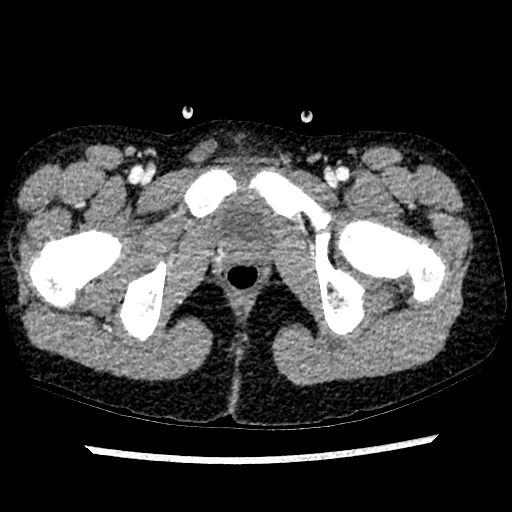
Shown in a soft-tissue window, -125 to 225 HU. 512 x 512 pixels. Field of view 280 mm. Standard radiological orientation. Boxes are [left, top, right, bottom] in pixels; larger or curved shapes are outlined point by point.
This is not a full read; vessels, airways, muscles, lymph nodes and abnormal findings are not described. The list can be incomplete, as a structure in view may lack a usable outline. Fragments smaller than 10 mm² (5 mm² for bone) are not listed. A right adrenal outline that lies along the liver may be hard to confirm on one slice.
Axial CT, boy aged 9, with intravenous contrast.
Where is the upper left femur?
Outline 358,220 382,225 420,242 439,257 444,273 436,291 427,300 418,301 414,297 414,282 409,273 379,276 361,271 351,264 342,251 340,235 347,224.
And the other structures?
Upper right femur: outline 89,232 104,232 114,237 120,245 119,254 106,269 83,284 69,303 54,305 48,302 32,281 30,269 33,262 49,242
Bladder: outline 238,188 250,188 262,196 271,212 269,235 265,241 256,245 233,245 215,235 211,228 212,217 217,206
Rectum: [224, 262, 259, 291]
Remaining bones: [120, 262, 166, 340]; [185, 169, 236, 216]; outline 263,171 270,171 280,175 307,195 324,213 329,215 330,219 325,227 317,229 311,218 303,210 296,212 291,217 277,213 260,194 258,189 250,187 251,181; outline 326,232 329,234 326,254 330,265 335,270 339,269 349,275 364,290 361,298 363,316 351,331 344,334 336,333 327,324 317,280 315,268 316,236
Body surface (skin): outline 211,120 258,122 315,135 370,130 403,132 427,138 450,152 467,170 487,205 507,290 505,311 488,355 468,371 393,405 340,419 287,426 245,425 228,420 187,423 147,417 85,399 35,378 20,354 1,298 1,213 23,155 40,140 75,126 115,125 172,132